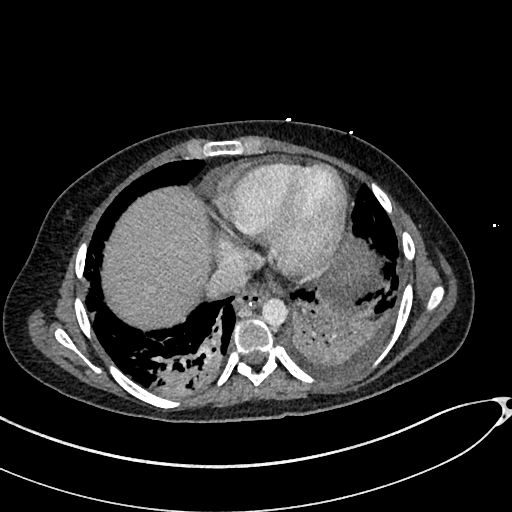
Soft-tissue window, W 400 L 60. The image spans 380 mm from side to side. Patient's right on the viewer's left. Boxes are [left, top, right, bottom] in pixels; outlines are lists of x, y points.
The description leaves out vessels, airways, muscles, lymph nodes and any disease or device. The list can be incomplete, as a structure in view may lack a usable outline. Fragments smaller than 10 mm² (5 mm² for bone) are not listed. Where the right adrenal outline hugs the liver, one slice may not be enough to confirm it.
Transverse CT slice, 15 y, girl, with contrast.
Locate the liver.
Outline 177,185 190,187 207,214 213,238 212,272 205,281 202,298 183,321 165,328 140,330 120,319 104,297 101,280 104,249 116,223 131,204 148,192; 70.0 cm².
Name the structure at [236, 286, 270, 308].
Esophagus.
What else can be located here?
- Spinal canal: [246, 350, 263, 365]
- Right lung: outline 181,160 201,160 204,165 185,183 163,185 139,195 120,214 103,241 98,267 102,300 119,320 144,334 182,324 205,302 228,300 235,321 225,347 222,343 222,307 210,331 193,352 169,357 153,356 150,359 157,366 148,371 154,378 145,386 114,362 96,335 96,313 86,303 90,290 90,282 84,274 86,254 100,218 127,186 164,164; 47.5 cm²
- Left lung: outline 364,185 369,189 385,212 395,234 397,252 393,259 381,253 375,247 369,236 363,237 354,232 352,212 356,203 358,191; 10.4 cm²
- Heart: outline 270,154 312,158 341,173 348,196 341,246 330,265 305,283 276,289 252,280 233,293 206,300 205,289 217,262 214,224 200,192 201,180 220,164; 93.1 cm²
- Right breast: [62, 205, 74, 222]
- Bones: outline 57,329 63,330 76,349 92,365 99,368 100,371 94,371 76,352 59,342 55,336 55,332; [75, 244, 86, 277]; outline 76,299 78,299 81,302 85,310 89,322 89,336 87,336 84,333 78,323 75,313; outline 111,367 114,367 129,380 151,394 166,400 177,402 178,404 174,407 164,408 153,405 136,397 117,382 111,373; [204, 141, 241, 155]; outline 233,352 236,352 238,360 233,366 227,379 219,385 218,381 228,363 230,355; [235, 325, 247, 352]; outline 253,320 259,320 264,323 271,335 271,346 273,348 275,348 276,346 282,347 289,358 312,379 310,382 305,382 294,376 277,356 274,357 274,361 276,364 274,369 256,386 247,376 238,371 238,365 241,362 248,366 253,374 259,375 264,371 263,367 266,364 270,355 270,353 267,350 262,351 258,347 263,347 269,343 268,332 260,325 254,323 252,321; outline 373,184 387,196 391,204 390,211 386,210 380,203 372,189; outline 408,285 411,287 412,301 407,319 391,347 386,354 376,363 375,362 392,339 402,297; [402, 232, 414, 259]; outline 438,287 440,287 443,290 441,298 435,306 429,308 428,304 432,293
- Skin surface: outline 245,120 293,120 347,132 380,150 409,176 449,226 469,263 473,312 459,348 428,372 369,399 311,415 239,423 171,423 121,415 63,395 23,369 2,336 1,311 57,198 93,167 141,140 190,126